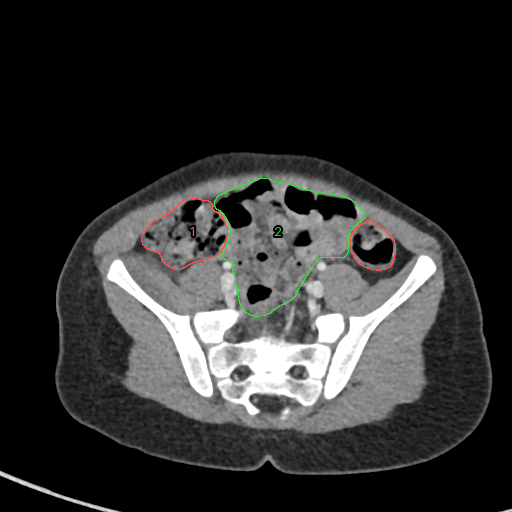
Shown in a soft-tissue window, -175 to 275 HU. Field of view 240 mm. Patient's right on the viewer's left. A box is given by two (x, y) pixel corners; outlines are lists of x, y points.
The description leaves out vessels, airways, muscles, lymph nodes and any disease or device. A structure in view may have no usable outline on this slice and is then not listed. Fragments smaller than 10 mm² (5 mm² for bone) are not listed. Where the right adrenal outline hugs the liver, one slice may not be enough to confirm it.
Axial CT, 5-year-old female, with contrast.
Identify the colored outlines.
1: large intestine
2: small intestine
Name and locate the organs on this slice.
- Small intestine: outline (259, 178) (345, 196) (363, 210) (365, 217) (349, 232) (348, 252) (344, 257) (319, 258) (291, 300) (270, 313) (254, 316) (242, 309) (232, 272) (234, 265) (222, 257) (230, 230) (224, 215) (215, 208) (214, 200) (228, 190); about 28.3 cm² on this slice
- Large intestine: outline (190, 198) (211, 202) (212, 208) (220, 213) (225, 221) (227, 237) (217, 255) (195, 261) (181, 269) (174, 269) (166, 265) (157, 252) (146, 248) (142, 244) (141, 237) (152, 221) (169, 213) (182, 200); outline (368, 220) (375, 222) (383, 228) (394, 240) (394, 259) (392, 264) (385, 269) (376, 270) (364, 267) (356, 261) (352, 254) (350, 236) (357, 226); about 13.2 cm² on this slice
- Skeleton: outline (115, 260) (122, 262) (135, 283) (156, 303) (175, 314) (189, 316) (189, 326) (206, 361) (212, 385) (212, 393) (209, 396) (202, 395) (191, 385) (174, 341) (158, 316) (118, 284) (108, 279) (107, 274); outline (224, 309) (238, 313) (222, 336) (222, 341) (231, 345) (262, 337) (290, 345) (315, 344) (319, 342) (316, 319) (335, 313) (342, 316) (342, 332) (334, 341) (322, 343) (330, 353) (320, 378) (321, 389) (313, 403) (304, 405) (295, 397) (274, 392) (254, 392) (248, 396) (248, 401) (258, 411) (251, 414) (243, 404) (223, 396) (218, 387) (219, 378) (211, 371) (208, 358) (210, 348) (217, 344) (206, 343) (200, 338) (194, 316) (198, 312) with a hole (239, 362) (247, 364) (254, 372) (243, 382) (228, 377) with a hole (295, 363) (306, 366) (309, 373) (306, 380) (292, 379) (285, 373); outline (421, 255) (432, 260) (435, 265) (434, 272) (379, 322) (369, 335) (345, 385) (333, 397) (327, 398) (324, 395) (326, 378) (337, 345) (349, 331) (349, 318) (351, 316) (364, 316) (386, 302) (407, 279)
- Outer skin contour: outline (231, 150) (294, 152) (326, 158) (381, 187) (429, 218) (449, 236) (475, 285) (492, 373) (487, 407) (466, 438) (427, 463) (391, 473) (300, 478) (265, 468) (236, 474) (183, 467) (150, 458) (91, 429) (67, 411) (55, 383) (58, 345) (56, 290) (64, 263) (77, 238) (98, 215) (156, 178) (203, 156)